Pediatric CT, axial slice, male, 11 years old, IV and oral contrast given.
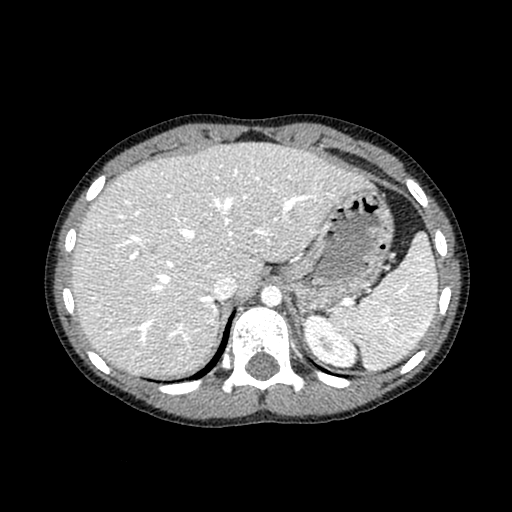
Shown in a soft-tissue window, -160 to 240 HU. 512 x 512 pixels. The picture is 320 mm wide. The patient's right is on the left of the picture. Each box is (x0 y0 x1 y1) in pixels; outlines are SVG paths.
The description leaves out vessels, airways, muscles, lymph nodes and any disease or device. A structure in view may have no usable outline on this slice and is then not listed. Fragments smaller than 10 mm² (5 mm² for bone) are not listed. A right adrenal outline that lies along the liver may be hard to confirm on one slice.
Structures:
| Organ or tissue | Where |
|---|---|
| Vertebral canal | (248 355 277 379) |
| Liver | outline M250 142L307 152L366 178L373 187L361 188L333 205L310 242L299 252L281 261H265L250 295L216 302L219 316L216 338L209 355L195 370L174 377H152L116 368L88 340L76 306L74 258L89 207L113 180L138 166L163 158L192 156L217 146Z; area 163.4 cm² |
| Spleen | outline M419 231L427 234L436 271L437 297L433 316L423 336L407 355L384 369H367L357 345L330 323V314L336 307L361 303L403 261Z; area 30.3 cm² |
| Stomach | outline M361 191H375L383 196L392 219L390 245L378 273L359 297H345L328 308L301 304L284 279L285 270L314 246L338 205L351 194Z; area 31.3 cm² |
| Left adrenal | (297 303 314 315) |
| Left kidney | (303 315 356 367); area 6.9 cm² |
| Bone | (63 288 74 312); (65 229 76 251); outline M101 176L104 177V183L102 188L94 198L88 200L86 198L87 191L91 185Z; (88 352 109 373); (160 381 200 394); outline M259 307L274 311L286 324L290 368L303 382L298 390L293 384L279 382L264 389L249 384H232L229 391L223 389L234 370L235 356L231 344L235 323L243 313Z with a hole M257 351L271 354L280 367L276 374L265 381L253 378L244 369L249 358Z; (223 354 229 367); outline M318 372L342 378L348 381L349 383L348 385L343 387H335L328 385L319 378Z; (341 298 353 305); (401 351 424 373); outline M408 180L413 181L422 190L427 200V204L425 206L422 205L409 190L407 185Z; (435 231 446 255); (439 287 450 313) |
| Body surface (skin) | outline M189 114L234 118L287 114L330 116L382 135L423 169L455 216L469 265V291L459 329L442 361L425 379L382 405L336 421L196 427L144 413L104 391L82 373L58 338L46 305V255L58 216L78 182L113 146L140 130Z |